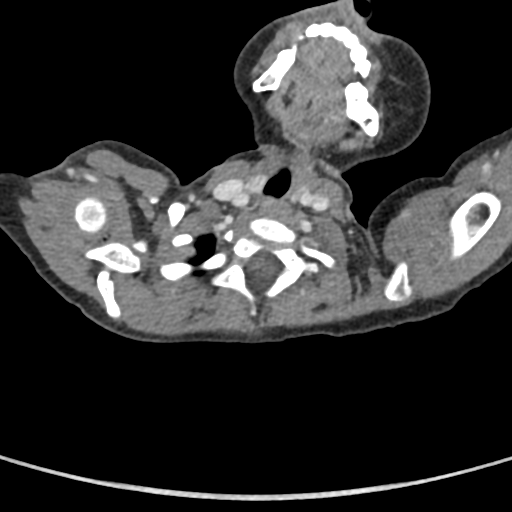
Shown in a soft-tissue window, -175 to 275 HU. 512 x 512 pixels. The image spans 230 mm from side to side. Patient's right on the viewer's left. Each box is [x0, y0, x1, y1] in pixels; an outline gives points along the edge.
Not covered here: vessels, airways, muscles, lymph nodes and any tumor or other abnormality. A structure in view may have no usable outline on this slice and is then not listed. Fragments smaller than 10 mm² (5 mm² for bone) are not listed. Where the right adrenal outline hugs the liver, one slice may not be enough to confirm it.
Axial CT image, 2-year-old boy, contrast given.
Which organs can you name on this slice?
Right lung, vertebral canal and esophagus.
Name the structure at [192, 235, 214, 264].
Right lung.
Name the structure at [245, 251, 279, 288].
Vertebral canal.
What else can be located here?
- Esophagus: [258, 201, 292, 221]; area 1.1 cm²
- Bone: [76, 199, 104, 231]; [89, 244, 139, 271]; outline 102,272 107,273 113,286 113,296 118,308 118,312 115,315 109,313 98,287 98,277; [162, 263, 188, 279]; [168, 204, 183, 223]; [174, 234, 189, 245]; [206, 255, 223, 267]; [217, 266, 245, 292]; [235, 239, 257, 257]; [252, 219, 293, 242]; outline 288,49 294,50 295,57 279,84 273,89 260,91 257,90 254,87 254,84 258,78 274,62 282,51; outline 285,248 292,250 302,261 311,265 312,267 304,270 292,283 277,293 273,294 270,291 271,288 285,269 285,266 277,253 279,250; [306, 249, 331, 264]; outline 322,23 329,23 337,26 342,26 355,35 364,48 369,63 369,70 366,74 363,75 356,70 350,57 349,50 340,41 333,37 310,36 307,34 307,29 311,25; [345, 82, 377, 134]; [386, 266, 406, 298]; [451, 193, 499, 255]
- Body surface (skin): outline 332,0 358,1 374,26 411,46 423,61 430,84 429,110 417,137 401,151 365,163 353,172 350,188 355,205 361,211 369,210 399,186 441,172 475,144 510,129 510,267 441,314 376,331 345,336 305,336 265,343 157,343 130,339 95,323 54,290 1,233 1,172 37,172 87,145 113,141 144,152 180,176 194,177 242,150 250,141 251,123 234,79 239,54 250,38 273,20 317,1